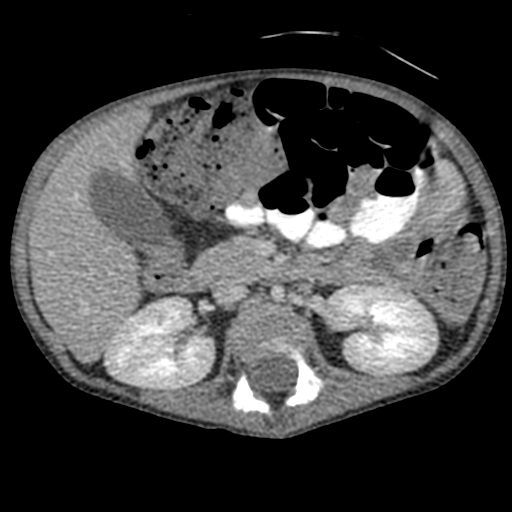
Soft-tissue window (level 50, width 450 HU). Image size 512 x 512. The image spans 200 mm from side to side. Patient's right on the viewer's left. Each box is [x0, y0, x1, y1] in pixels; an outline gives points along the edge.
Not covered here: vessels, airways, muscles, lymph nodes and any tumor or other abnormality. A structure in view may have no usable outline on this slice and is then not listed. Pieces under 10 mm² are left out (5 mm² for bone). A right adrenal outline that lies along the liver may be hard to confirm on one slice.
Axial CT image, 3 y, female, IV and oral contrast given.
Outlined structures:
The spinal canal is at [252, 361, 295, 393]. The liver is at outline 139,110 148,111 149,116 132,143 135,173 101,163 89,170 83,183 90,217 101,230 120,241 133,258 139,275 138,297 127,316 108,335 97,355 91,360 79,361 61,340 36,299 29,263 30,226 42,189 63,156 104,124; 25.6 cm². Gallbladder: outline 101,166 113,169 134,181 159,205 170,229 169,236 163,243 149,247 134,245 100,224 88,202 87,182 91,174; 6.7 cm². Pancreas: outline 234,237 258,238 267,241 273,246 273,254 265,268 251,281 229,282 219,280 204,266 196,262 197,257 208,248; 4.0 cm². Duodenum at [184, 267, 213, 292]; [286, 263, 375, 284]; 3.2 cm². Small intestine at outline 270,75 353,86 409,108 435,132 455,164 465,188 462,204 443,217 383,241 322,250 291,241 268,227 219,223 222,212 271,179 282,165 274,136 261,126 249,100 253,85; 43.2 cm². Large intestine at outline 231,84 243,85 253,119 275,150 275,166 261,180 211,214 198,215 174,208 158,198 142,177 137,159 140,138 160,109; [142, 244, 185, 291]; outline 464,208 474,211 481,223 486,245 486,269 472,313 465,323 455,326 441,318 413,292 390,283 383,270 383,261 395,244; 34.1 cm². Right kidney: outline 166,297 187,300 193,308 196,328 213,338 215,353 209,371 196,383 176,389 142,388 114,379 103,362 108,343 134,313; 11.7 cm². Left kidney at outline 351,285 390,287 419,299 437,325 438,344 431,359 414,371 397,375 371,374 350,366 342,355 341,344 356,328 333,310 329,299 336,290; 11.5 cm². The bones are at outline 242,378 244,378 247,382 253,397 267,405 268,409 266,412 261,412 258,410 244,411 242,409 237,409 234,406 234,392 239,381; outline 295,353 297,353 301,357 302,361 321,381 321,385 317,391 316,396 313,399 305,403 289,405 287,401 296,392 295,388 299,374 299,361 292,356. Skin surface at outline 277,68 322,70 390,88 440,114 469,141 489,175 508,232 507,290 482,347 462,371 430,391 312,431 274,439 181,423 107,401 75,387 48,362 35,344 12,289 12,226 22,189 34,163 73,122 129,94 212,74.